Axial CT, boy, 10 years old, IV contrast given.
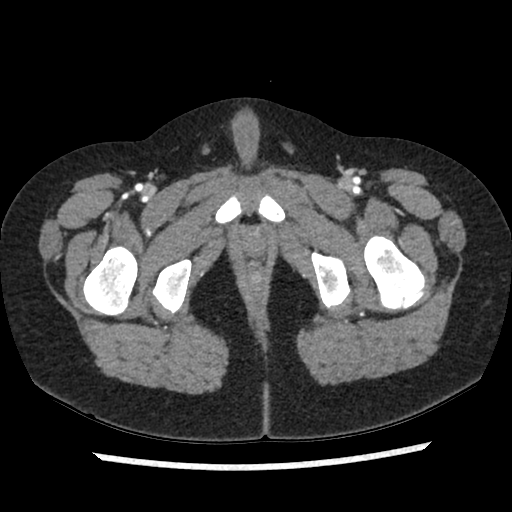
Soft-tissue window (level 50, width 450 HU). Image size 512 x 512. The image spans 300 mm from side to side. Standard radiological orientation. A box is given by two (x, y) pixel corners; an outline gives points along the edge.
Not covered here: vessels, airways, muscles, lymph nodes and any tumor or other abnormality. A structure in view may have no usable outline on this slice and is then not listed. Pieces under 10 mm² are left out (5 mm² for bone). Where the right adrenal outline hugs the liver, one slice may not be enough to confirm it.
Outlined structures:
Right proximal femur: outline (114, 247) (124, 247) (132, 254) (137, 263) (137, 274) (124, 310) (118, 314) (109, 315) (97, 310) (86, 301) (83, 284) (106, 251). Prostate at (238, 226)-(267, 257). The rectum is at (246, 260)-(264, 300). Left proximal femur: outline (373, 236) (382, 236) (389, 239) (419, 269) (424, 289) (422, 296) (413, 305) (397, 310) (382, 305) (377, 284) (364, 260) (364, 247). Other bones at (153, 259)-(191, 312); (215, 197)-(241, 222); (259, 195)-(284, 221); (311, 252)-(349, 307). Outer skin contour at outline (239, 97) (260, 98) (299, 110) (348, 134) (398, 138) (422, 144) (464, 166) (489, 191) (510, 224) (510, 298) (489, 358) (470, 388) (421, 415) (359, 435) (320, 441) (264, 439) (248, 443) (205, 444) (165, 441) (115, 429) (64, 406) (34, 381) (16, 343) (1, 298) (1, 219) (18, 192) (42, 168) (73, 150) (101, 142) (137, 140) (190, 110).